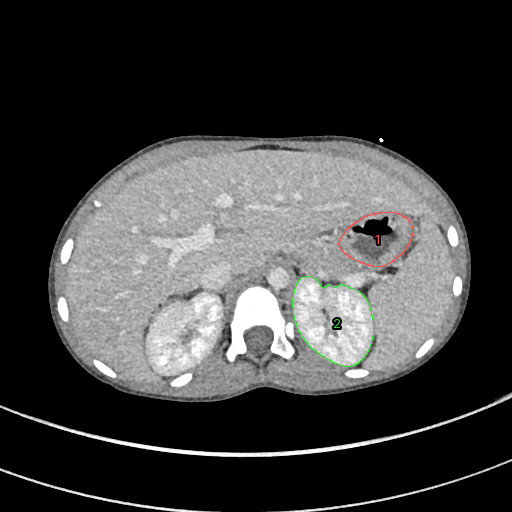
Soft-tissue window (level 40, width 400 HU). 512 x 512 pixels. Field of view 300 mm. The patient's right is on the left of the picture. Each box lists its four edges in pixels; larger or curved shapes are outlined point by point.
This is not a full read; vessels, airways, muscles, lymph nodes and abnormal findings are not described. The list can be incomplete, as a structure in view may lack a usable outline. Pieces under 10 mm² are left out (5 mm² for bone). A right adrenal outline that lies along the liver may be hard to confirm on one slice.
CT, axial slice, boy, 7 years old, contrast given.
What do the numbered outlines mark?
1: stomach
2: left kidney
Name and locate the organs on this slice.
The liver is at outline (260, 150) (326, 154) (362, 162) (417, 193) (433, 209) (439, 221) (394, 210) (371, 211) (311, 237) (288, 241) (260, 265) (246, 271) (233, 273) (227, 261) (212, 261) (203, 269) (193, 289) (164, 298) (145, 322) (143, 354) (159, 380) (136, 380) (104, 363) (78, 335) (68, 304) (68, 272) (83, 226) (127, 183) (143, 174) (185, 160). The right kidney is at outline (201, 292) (216, 294) (223, 306) (223, 320) (213, 347) (201, 361) (180, 373) (158, 374) (150, 366) (146, 356) (145, 341) (150, 325) (156, 315) (170, 303) (176, 300) (188, 301). The large intestine is at outline (167, 298) (169, 300) (156, 312) (147, 326) (146, 324) (152, 312) (162, 301). Right adrenal gland at left=209, top=287, right=225, bottom=293. Spinal canal at left=245, top=326, right=273, bottom=351. Left kidney: outline (305, 276) (315, 278) (322, 287) (343, 284) (359, 291) (366, 298) (373, 319) (373, 336) (367, 353) (358, 363) (350, 366) (334, 363) (312, 349) (301, 336) (294, 320) (292, 298) (297, 281). The pancreas is at outline (307, 244) (315, 246) (326, 246) (329, 244) (334, 244) (344, 255) (355, 262) (366, 266) (368, 270) (357, 271) (338, 278) (332, 278) (326, 271) (306, 264) (297, 255) (296, 251) (300, 247). The left adrenal gland is at left=300, top=267, right=319, bottom=278. Stomach at outline (379, 212) (395, 212) (406, 217) (411, 222) (413, 233) (407, 247) (399, 256) (385, 265) (373, 266) (357, 261) (345, 254) (340, 249) (338, 242) (345, 230) (354, 222) (364, 216). The spleen is at outline (421, 218) (436, 225) (451, 257) (449, 306) (439, 326) (405, 359) (386, 367) (366, 368) (363, 363) (377, 339) (369, 290) (398, 271) (420, 240). Bones at left=57, top=297, right=68, bottom=321; left=60, top=239, right=73, bottom=263; left=94, top=360, right=115, bottom=377; left=171, top=373, right=191, bottom=386; outline (256, 286) (268, 290) (273, 295) (277, 301) (284, 324) (292, 324) (293, 336) (291, 337) (285, 332) (284, 335) (292, 347) (293, 353) (288, 358) (274, 353) (271, 350) (274, 339) (273, 330) (265, 324) (252, 325) (245, 329) (242, 334) (246, 350) (243, 353) (236, 354) (233, 360) (230, 361) (226, 354) (232, 343) (231, 324) (234, 319) (238, 298) (248, 288); left=346, top=369, right=368, bottom=377; left=416, top=339, right=433, bottom=357; left=447, top=226, right=458, bottom=246; left=453, top=277, right=462, bottom=295. The skin surface is at outline (191, 135) (262, 138) (348, 136) (380, 144) (417, 165) (454, 204) (469, 245) (471, 273) (467, 301) (449, 339) (423, 364) (397, 379) (327, 395) (305, 395) (262, 387) (221, 401) (185, 403) (125, 393) (89, 373) (64, 345) (50, 310) (48, 273) (58, 235) (78, 202) (111, 169) (151, 144).